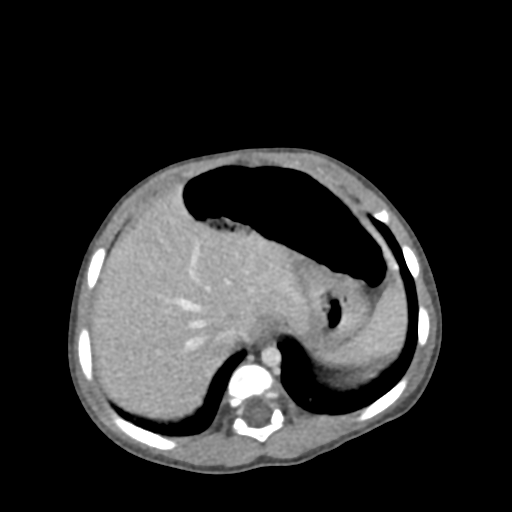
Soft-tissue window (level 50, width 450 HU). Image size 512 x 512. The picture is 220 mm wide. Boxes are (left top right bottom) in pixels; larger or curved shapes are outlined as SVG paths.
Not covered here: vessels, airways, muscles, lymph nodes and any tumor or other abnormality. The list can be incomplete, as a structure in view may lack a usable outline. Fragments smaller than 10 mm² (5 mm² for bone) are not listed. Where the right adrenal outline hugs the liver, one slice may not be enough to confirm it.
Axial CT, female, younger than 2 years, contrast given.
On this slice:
[{"structure": "spinal canal", "location": ["outline M254 397H261L265 399L270 407L269 419L264 424L258 426L249 423L243 414L244 404Z"]},
{"structure": "right lung", "location": ["outline M236 355H241V358L231 370L227 378L217 404V408L209 423L200 431H196L193 433L175 432L174 429L177 426L183 425L191 419L195 418L202 410L206 403V399L210 392L212 383L217 374L223 366L233 356Z"]},
{"structure": "left lung", "location": ["outline M378 225L386 228L396 242L415 291L417 328L411 358L401 376L384 393L355 409L341 410V406L336 403H332L329 408L320 404L314 407L316 402L310 394L307 396V406L301 405L288 392L282 381L284 357L281 345L290 346L299 353L307 377L321 395L326 399L330 396L338 401L369 388L396 364L406 347L410 329V306L406 283L394 250Z"]},
{"structure": "esophagus", "location": ["outline M260 320H270L275 325L276 336L271 344L257 347L249 343L248 336L253 327Z"]},
{"structure": "liver", "location": ["outline M171 191L175 193L183 216L196 228L256 240L285 252L301 286L310 321L304 332L284 320L259 317L249 328L245 341L216 364L201 396L191 408L177 415L152 417L123 409L104 389L93 355L92 308L98 280L119 239L148 206Z"]},
{"structure": "spleen", "location": ["outline M390 284L395 285L403 296L406 312L405 331L397 348L375 359L354 365L330 363L320 358L316 354L317 351L335 348L358 333L369 322L382 292Z"]},
{"structure": "stomach", "location": ["outline M300 260L310 262L332 278L356 286L368 302L370 309L368 320L359 330L332 347L317 349L307 341L311 328V308L296 268V262Z"]},
{"structure": "large intestine", "location": ["outline M230 162L297 166L314 172L333 185L362 216L387 254L389 275L377 296L372 298L358 285L328 273L316 263L283 247L193 223L179 202L183 182L202 170Z"]},
{"structure": "bones", "location": ["(78 330 91 378)", "(87 249 104 287)", "outline M116 418H119L138 428L169 440L174 443V446L169 449H160L141 442L123 431L115 422Z", "outline M246 365H256L263 368L270 375L272 380L271 384L261 393L252 394L244 398L237 405H232L230 401L233 396L229 392L230 381L235 372L242 366Z", "outline M276 409L280 411L283 418L281 426L274 430L263 441L249 435L240 434L234 428V423L238 418L241 419L249 428H263L268 426L272 422L271 418L274 410Z", "outline M402 381H405V385L401 393L392 403L371 417L360 419L362 414L372 404Z", "(375 210 388 222)", "(403 246 419 277)", "(418 307 429 344)"]},
{"structure": "skin surface", "location": ["outline M266 148H297L334 158L366 178L391 203L415 237L437 294L441 337L435 364L421 394L400 415L305 461L235 473H200L155 463L115 443L92 420L74 387L68 363V322L80 265L112 207L147 176L186 160Z"]}]